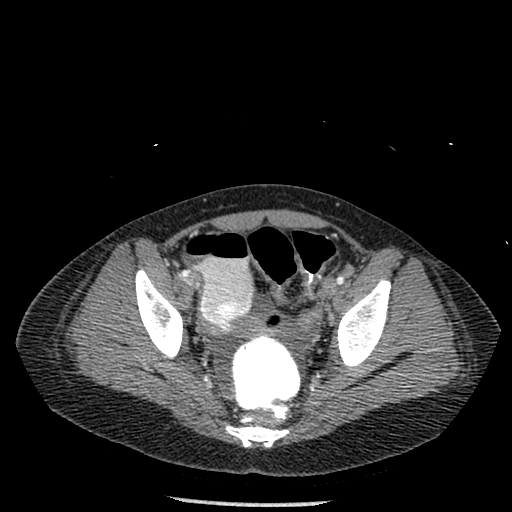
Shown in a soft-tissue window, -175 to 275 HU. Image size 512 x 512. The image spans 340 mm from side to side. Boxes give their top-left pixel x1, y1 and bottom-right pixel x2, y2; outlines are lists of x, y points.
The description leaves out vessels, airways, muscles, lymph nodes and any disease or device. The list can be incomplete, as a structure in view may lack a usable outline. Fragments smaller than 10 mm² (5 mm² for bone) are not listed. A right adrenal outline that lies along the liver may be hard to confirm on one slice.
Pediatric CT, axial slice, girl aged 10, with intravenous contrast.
Outlined structures:
- Small intestine: outline [224, 232, 238, 232, 244, 239, 253, 278, 253, 301, 249, 310, 237, 318, 231, 327, 221, 332, 208, 332, 200, 326, 197, 319, 201, 290, 198, 265, 213, 252, 220, 235]
- Large intestine: x1=182 y1=233 x2=217 y2=262; outline [263, 225, 286, 231, 322, 232, 335, 242, 337, 253, 316, 283, 313, 300, 296, 306, 278, 307, 296, 324, 301, 335, 305, 367, 297, 393, 290, 400, 245, 409, 221, 393, 210, 343, 217, 335, 244, 342, 261, 331, 254, 302, 258, 295, 270, 288, 250, 256, 245, 235]
- Rectum: x1=240 y1=403 x2=289 y2=427
- Uterus and cervix: x1=234 y1=317 x2=259 y2=338
- Gonad (ovary): x1=303 y1=304 x2=321 y2=345
- Bones: outline [139, 270, 145, 272, 153, 286, 174, 307, 182, 319, 181, 343, 177, 353, 172, 357, 169, 357, 156, 347, 143, 324, 139, 313, 135, 285, 136, 274]; outline [227, 426, 231, 426, 233, 428, 258, 426, 271, 430, 287, 430, 288, 432, 285, 435, 274, 440, 272, 444, 268, 447, 264, 445, 262, 441, 254, 440, 249, 440, 248, 441, 250, 444, 248, 446, 245, 446, 237, 436, 228, 432, 226, 429]; outline [381, 280, 386, 280, 390, 284, 386, 317, 381, 335, 367, 357, 357, 365, 346, 365, 339, 351, 337, 339, 339, 323, 345, 313, 369, 294]
- Skin surface: outline [247, 184, 286, 184, 309, 188, 341, 198, 369, 212, 406, 233, 455, 270, 489, 308, 497, 323, 497, 338, 489, 359, 467, 399, 432, 439, 400, 455, 326, 475, 237, 475, 191, 469, 152, 459, 79, 427, 55, 412, 44, 399, 28, 372, 17, 343, 22, 318, 43, 286, 76, 256, 119, 227, 177, 202]